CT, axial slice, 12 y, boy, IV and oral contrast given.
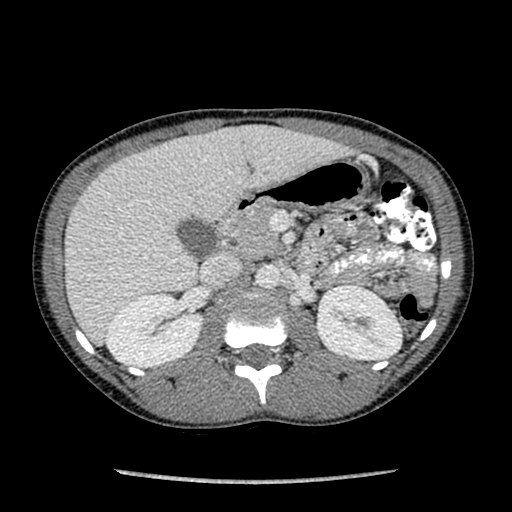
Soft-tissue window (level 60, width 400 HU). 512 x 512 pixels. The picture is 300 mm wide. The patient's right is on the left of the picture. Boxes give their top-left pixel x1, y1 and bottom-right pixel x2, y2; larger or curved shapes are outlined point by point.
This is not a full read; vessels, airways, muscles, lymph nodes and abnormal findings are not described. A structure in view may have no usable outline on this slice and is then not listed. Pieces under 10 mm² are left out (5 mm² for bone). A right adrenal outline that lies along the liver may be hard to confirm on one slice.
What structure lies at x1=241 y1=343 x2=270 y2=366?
Vertebral canal.
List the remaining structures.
- Liver: outline [243, 124, 285, 128, 331, 140, 355, 151, 247, 191, 214, 222, 195, 216, 182, 219, 174, 228, 174, 236, 197, 262, 197, 283, 186, 290, 152, 291, 132, 297, 114, 314, 103, 344, 94, 345, 76, 321, 66, 294, 65, 230, 76, 200, 98, 173, 123, 158, 177, 138]; area 92.7 cm²
- Right kidney: outline [156, 293, 170, 294, 201, 314, 201, 327, 194, 345, 185, 354, 154, 367, 139, 368, 117, 361, 106, 345, 106, 336, 116, 315, 131, 301]; area 18.7 cm²
- Gallbladder: x1=176 y1=219 x2=217 y2=257; area 4.1 cm²
- Duodenum: outline [244, 197, 255, 200, 257, 204, 256, 207, 243, 218, 238, 229, 232, 235, 223, 234, 217, 227, 218, 221]; area 2.7 cm²
- Pancreas: x1=239 y1=207 x2=279 y2=258; area 5.4 cm²
- Stomach: outline [340, 159, 358, 162, 367, 175, 367, 192, 356, 202, 325, 209, 298, 209, 262, 203, 253, 195, 259, 188, 284, 182, 312, 168]; area 13.4 cm²
- Small bowel: outline [357, 210, 364, 210, 390, 243, 408, 244, 417, 253, 435, 256, 437, 276, 430, 305, 424, 306, 412, 291, 405, 291, 390, 302, 358, 283, 342, 282, 319, 288, 308, 272, 294, 266, 296, 247, 316, 217, 330, 211]; area 29.2 cm²
- Left kidney: outline [341, 285, 363, 287, 385, 302, 402, 333, 401, 346, 395, 354, 379, 360, 359, 360, 338, 354, 322, 342, 316, 328, 318, 304, 326, 290]; area 17.7 cm²
- Large bowel: outline [392, 173, 399, 174, 414, 185, 429, 204, 435, 241, 428, 249, 417, 249, 406, 241, 392, 243, 373, 219, 371, 212, 376, 188, 384, 177]; x1=397 y1=292 x2=432 y2=338; area 15.6 cm²
- Bone: x1=77 y1=333 x2=92 y2=351; x1=130 y1=368 x2=142 y2=375; x1=225 y1=321 x2=285 y2=347; outline [271, 364, 276, 364, 279, 366, 280, 371, 277, 374, 271, 376, 267, 380, 265, 385, 265, 400, 262, 401, 253, 383, 247, 378, 238, 375, 236, 373, 236, 368, 238, 366, 249, 366, 256, 370, 260, 370]; x1=374 y1=362 x2=386 y2=369; x1=421 y1=321 x2=435 y2=338; x1=442 y1=262 x2=450 y2=277
- Body surface (skin): outline [203, 108, 308, 108, 364, 118, 420, 146, 441, 164, 454, 182, 467, 213, 473, 243, 473, 284, 469, 301, 455, 332, 436, 359, 402, 392, 372, 413, 321, 427, 271, 422, 225, 429, 177, 429, 158, 425, 132, 415, 98, 390, 66, 357, 48, 330, 34, 292, 32, 250, 42, 205, 57, 177, 86, 149, 123, 128, 155, 116]